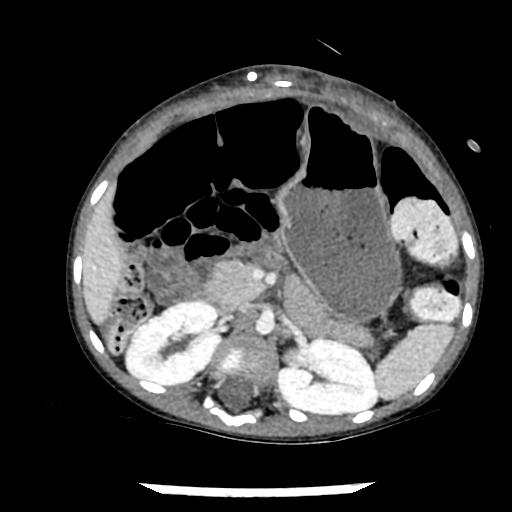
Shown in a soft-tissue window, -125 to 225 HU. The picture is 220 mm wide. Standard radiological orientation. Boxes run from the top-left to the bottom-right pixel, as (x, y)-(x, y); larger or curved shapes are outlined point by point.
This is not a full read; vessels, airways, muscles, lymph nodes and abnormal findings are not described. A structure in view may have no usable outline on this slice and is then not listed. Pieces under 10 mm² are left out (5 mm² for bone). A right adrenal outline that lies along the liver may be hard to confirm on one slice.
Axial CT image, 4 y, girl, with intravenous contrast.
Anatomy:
| Label | Position |
|---|---|
| Liver | outline (112, 183) (108, 218) (112, 231) (121, 245) (122, 254) (111, 300) (102, 321) (98, 324) (90, 316) (83, 294) (83, 248) (92, 213) |
| Large intestine | outline (272, 96) (292, 96) (304, 106) (299, 138) (302, 158) (296, 175) (275, 192) (235, 187) (202, 197) (155, 232) (148, 242) (144, 258) (144, 294) (151, 313) (129, 336) (120, 355) (113, 356) (98, 329) (116, 290) (124, 250) (110, 216) (118, 172) (163, 131) (186, 118) (225, 104); outline (388, 144) (399, 144) (416, 157) (453, 212) (462, 251) (459, 277) (463, 286) (461, 312) (454, 324) (416, 322) (406, 313) (410, 292) (431, 273) (398, 247) (390, 229) (378, 175) (381, 151) |
| Right kidney | outline (187, 300) (203, 300) (217, 311) (217, 320) (210, 328) (221, 339) (210, 361) (201, 371) (178, 385) (165, 385) (132, 375) (126, 369) (124, 355) (133, 333) (145, 321) |
| Small intestine | outline (233, 189) (269, 194) (283, 218) (279, 229) (282, 245) (322, 304) (340, 320) (371, 323) (385, 342) (384, 353) (374, 363) (371, 364) (359, 349) (345, 342) (308, 337) (282, 307) (283, 275) (250, 260) (221, 259) (213, 265) (205, 284) (188, 298) (162, 307) (156, 305) (146, 286) (146, 254) (152, 237) (195, 202) |
| Duodenum | (192, 289)-(236, 314) |
| Pancreas | (206, 260)-(265, 303) |
| Spinal canal | (217, 378)-(252, 414) |
| Left kidney | outline (316, 339) (346, 344) (363, 356) (372, 372) (377, 392) (373, 406) (348, 414) (320, 414) (296, 409) (284, 400) (277, 382) (279, 370) (292, 365) (299, 351) |
| Stomach | outline (315, 102) (340, 111) (368, 130) (379, 194) (398, 260) (399, 280) (392, 301) (383, 312) (358, 322) (343, 319) (330, 310) (293, 261) (282, 237) (285, 218) (278, 201) (304, 169) (308, 147) (306, 114) |
| Spleen | outline (430, 323) (446, 324) (455, 330) (443, 353) (415, 386) (396, 397) (383, 399) (378, 393) (375, 378) (375, 370) (379, 362) (415, 328) |
| Bones | (74, 257)-(82, 282); (90, 331)-(103, 352); (91, 181)-(107, 203); (140, 380)-(164, 393); outline (207, 398) (209, 398) (213, 403) (213, 408) (216, 407) (231, 417) (250, 414) (255, 418) (255, 421) (253, 423) (245, 422) (239, 425) (228, 425) (218, 415) (212, 413) (210, 411) (210, 407) (206, 407) (204, 405); (223, 351)-(239, 368); (289, 409)-(306, 421); (353, 411)-(372, 422); (414, 373)-(434, 395); (462, 233)-(474, 258); (462, 304)-(472, 326) |
| Skin surface | outline (264, 64) (294, 65) (332, 74) (360, 84) (400, 107) (440, 150) (467, 200) (479, 233) (483, 255) (479, 312) (471, 340) (459, 364) (438, 392) (421, 407) (393, 425) (363, 435) (318, 443) (272, 444) (229, 439) (170, 423) (140, 408) (112, 387) (84, 354) (71, 324) (66, 299) (70, 229) (88, 184) (111, 148) (139, 118) (171, 96) (220, 74) |